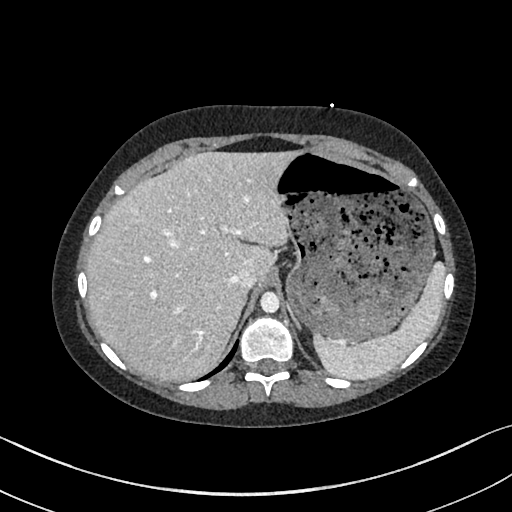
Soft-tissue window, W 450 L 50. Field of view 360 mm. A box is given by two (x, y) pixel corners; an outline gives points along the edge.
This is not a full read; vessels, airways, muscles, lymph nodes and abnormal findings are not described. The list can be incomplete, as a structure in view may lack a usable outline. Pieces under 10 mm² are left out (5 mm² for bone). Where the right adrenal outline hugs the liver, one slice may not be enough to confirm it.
Pediatric CT, axial slice, 13 y, male, contrast given.
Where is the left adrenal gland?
Outline (286, 302) (300, 325) (300, 329) (298, 329) (291, 318).
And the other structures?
- Spinal canal: (259, 358)-(275, 374)
- Right lung: outline (234, 347) (235, 351) (229, 362) (222, 369) (213, 372)
- Liver: outline (299, 150) (302, 151) (292, 155) (281, 168) (273, 185) (286, 241) (269, 249) (269, 268) (247, 291) (233, 331) (215, 363) (201, 374) (177, 382) (154, 379) (133, 370) (99, 332) (89, 300) (90, 254) (110, 209) (139, 184) (193, 154)
- Spleen: outline (437, 262) (443, 265) (443, 298) (437, 319) (428, 334) (401, 362) (369, 378) (336, 375) (322, 365) (313, 343) (316, 334) (349, 346) (391, 334) (418, 303)
- Stomach: outline (307, 152) (387, 176) (414, 194) (427, 212) (434, 240) (433, 261) (416, 303) (387, 333) (357, 343) (346, 343) (308, 328) (289, 301) (286, 281) (296, 261) (297, 249) (276, 198) (276, 183) (288, 162)
- Bones: (78, 273)-(86, 296); (89, 216)-(101, 235); outline (102, 344) (105, 344) (112, 350) (125, 368) (122, 368) (115, 364) (104, 353) (101, 345); (115, 186)-(123, 194); (180, 380)-(209, 391); (242, 318)-(291, 361); outline (282, 371) (286, 371) (289, 374) (289, 376) (283, 380) (276, 380) (271, 385) (268, 394) (266, 393) (264, 385) (260, 381) (248, 381) (245, 378) (248, 372) (257, 373) (269, 377); (326, 378)-(349, 388); outline (424, 342) (426, 345) (423, 351) (410, 364) (405, 367) (402, 367) (402, 364) (410, 354) (420, 344); (408, 178)-(416, 185); (434, 214)-(444, 233); (444, 274)-(453, 297)
- Skin surface: outline (224, 104) (331, 106) (353, 110) (390, 124) (420, 149) (463, 217) (475, 260) (475, 297) (471, 319) (457, 355) (443, 372) (390, 401) (353, 415) (287, 427) (226, 427) (177, 421) (142, 411) (106, 391) (75, 362) (56, 325) (52, 276) (62, 234) (76, 206) (109, 159) (139, 130) (175, 112)